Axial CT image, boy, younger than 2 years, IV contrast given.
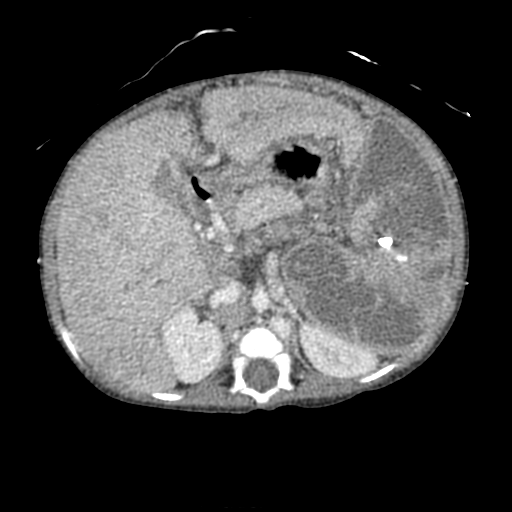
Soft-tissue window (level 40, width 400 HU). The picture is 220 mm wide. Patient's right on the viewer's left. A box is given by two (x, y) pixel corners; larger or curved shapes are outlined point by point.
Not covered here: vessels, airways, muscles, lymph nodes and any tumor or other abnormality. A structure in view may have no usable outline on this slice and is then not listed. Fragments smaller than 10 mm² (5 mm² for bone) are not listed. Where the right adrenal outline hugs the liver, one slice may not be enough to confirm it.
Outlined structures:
| Label | Position |
|---|---|
| Liver | outline (182, 108) (189, 112) (207, 157) (197, 164) (186, 162) (174, 181) (174, 188) (213, 284) (198, 303) (176, 305) (159, 320) (159, 338) (175, 384) (163, 391) (150, 392) (129, 387) (102, 373) (74, 340) (62, 308) (56, 233) (72, 179) (88, 151) (99, 140) (143, 116); outline (233, 85) (299, 90) (357, 113) (365, 121) (367, 129) (358, 161) (346, 167) (342, 163) (342, 140) (335, 135) (315, 132) (285, 137) (252, 160) (240, 160) (224, 151) (205, 136) (203, 100) (207, 92) |
| Right kidney | outline (187, 305) (196, 310) (200, 322) (207, 321) (214, 324) (220, 330) (223, 340) (223, 350) (217, 365) (209, 375) (195, 383) (186, 383) (177, 376) (166, 352) (161, 331) (164, 318) (173, 310) |
| Duodenum | (190, 174)-(213, 202) |
| Stomach | outline (297, 140) (317, 143) (329, 154) (329, 179) (319, 187) (301, 190) (284, 183) (255, 182) (219, 199) (202, 177) (204, 172) (220, 164) (253, 162) (274, 148) |
| Pancreas | (230, 184)-(303, 234) |
| Spinal canal | (244, 358)-(277, 391) |
| Spleen | outline (379, 114) (407, 129) (431, 159) (445, 192) (452, 232) (450, 264) (435, 321) (416, 344) (393, 355) (381, 355) (314, 325) (292, 297) (282, 276) (279, 259) (286, 245) (299, 236) (330, 236) (347, 248) (351, 246) (344, 228) (345, 197) (368, 143) (372, 119) |
| Left kidney | outline (302, 324) (307, 324) (336, 338) (367, 348) (377, 355) (377, 365) (371, 371) (353, 377) (335, 377) (321, 372) (310, 362) (303, 350) (299, 338) (299, 330) |
| Bones | (62, 330)-(77, 357); (153, 393)-(180, 400); outline (255, 328) (264, 328) (272, 333) (281, 344) (279, 353) (284, 353) (289, 358) (287, 380) (291, 388) (278, 388) (264, 402) (257, 401) (253, 396) (243, 393) (239, 389) (232, 391) (236, 381) (234, 360) (241, 357) (244, 358) (241, 377) (247, 388) (263, 394) (275, 388) (278, 384) (279, 369) (277, 364) (270, 357) (259, 355) (251, 357) (240, 350) (240, 344) (244, 336); outline (392, 364) (394, 365) (390, 370) (375, 379) (369, 381) (361, 380) |
| Skin surface | outline (272, 69) (312, 72) (358, 86) (399, 109) (436, 143) (455, 173) (467, 217) (467, 278) (457, 314) (436, 349) (410, 373) (388, 385) (330, 405) (206, 413) (149, 407) (116, 399) (91, 384) (73, 366) (58, 345) (47, 318) (38, 269) (38, 240) (42, 215) (56, 181) (78, 147) (104, 122) (132, 104) (179, 84) (225, 74) |